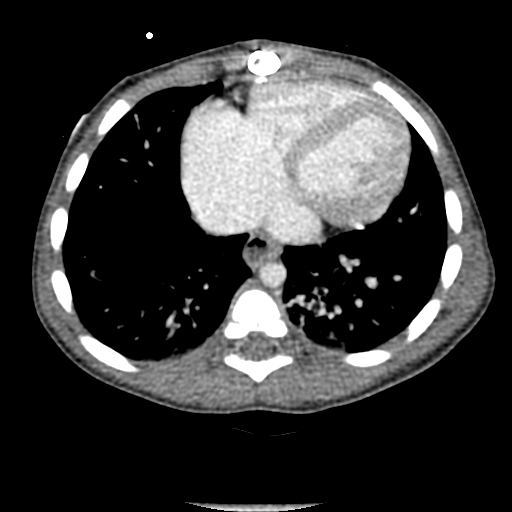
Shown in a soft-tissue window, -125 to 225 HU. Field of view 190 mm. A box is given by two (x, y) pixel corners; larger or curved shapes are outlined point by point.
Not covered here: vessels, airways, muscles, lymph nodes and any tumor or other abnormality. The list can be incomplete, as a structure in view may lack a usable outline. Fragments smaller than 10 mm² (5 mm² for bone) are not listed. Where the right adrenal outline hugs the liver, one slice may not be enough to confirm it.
Transverse CT slice, male under 2 years old, with intravenous and oral contrast.
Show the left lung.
Outline (413, 130) (427, 147) (442, 187) (446, 246) (439, 276) (427, 301) (399, 332) (369, 349) (350, 351) (332, 333) (309, 334) (306, 331) (308, 318) (332, 320) (342, 310) (337, 304) (329, 304) (325, 299) (327, 291) (318, 287) (308, 293) (285, 298) (287, 269) (282, 254) (288, 246) (321, 245) (334, 236) (362, 230) (380, 219) (404, 187) with a hole (343, 253) (359, 261) (350, 273) (339, 263) (338, 257).
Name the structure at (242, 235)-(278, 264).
Esophagus.
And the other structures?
Right lung: outline (216, 82) (220, 84) (219, 89) (192, 106) (181, 127) (179, 186) (190, 219) (206, 236) (246, 236) (240, 255) (250, 274) (235, 289) (221, 321) (209, 334) (192, 344) (177, 343) (154, 355) (128, 356) (98, 338) (78, 313) (64, 262) (64, 240) (72, 202) (94, 152) (110, 130) (139, 102) (162, 90) with a hole (185, 297) (191, 297) (200, 306) (193, 314) (196, 326) (179, 313) (177, 318) (182, 325) (172, 339) (166, 340) (164, 321)
Heart: outline (280, 74) (315, 75) (350, 82) (373, 92) (394, 108) (404, 120) (410, 140) (401, 189) (391, 204) (372, 221) (314, 243) (284, 243) (256, 229) (209, 234) (193, 218) (182, 187) (180, 146) (184, 126) (192, 112) (214, 94) (244, 80)
Spinal canal: (241, 332)-(272, 359)
Bones: (50, 209)-(67, 248); (52, 271)-(70, 310); (66, 155)-(87, 190); outline (85, 337) (92, 338) (110, 348) (123, 357) (133, 369) (122, 370) (101, 361) (85, 347) (82, 342) (82, 340); (99, 100)-(129, 133); (225, 290)-(286, 338); outline (229, 355) (234, 355) (244, 360) (249, 360) (253, 362) (260, 362) (268, 360) (278, 355) (284, 355) (290, 357) (291, 361) (285, 365) (272, 370) (261, 380) (257, 381) (245, 372) (227, 364) (225, 362) (225, 358); (348, 350)-(388, 366); outline (376, 82) (380, 82) (392, 89) (418, 113) (429, 128) (434, 138) (436, 144) (434, 150) (393, 104) (373, 88) (373, 85); (409, 300)-(439, 339); (442, 246)-(461, 287); (445, 192)-(461, 231)
Skin surface: outline (254, 39) (292, 42) (360, 56) (394, 74) (427, 103) (453, 144) (479, 209) (493, 262) (493, 290) (478, 322) (454, 348) (421, 373) (379, 393) (347, 405) (307, 414) (189, 413) (139, 398) (95, 378) (58, 347) (42, 324) (34, 304) (34, 240) (46, 194) (68, 139) (79, 121) (107, 92) (122, 80) (154, 66) (216, 46)